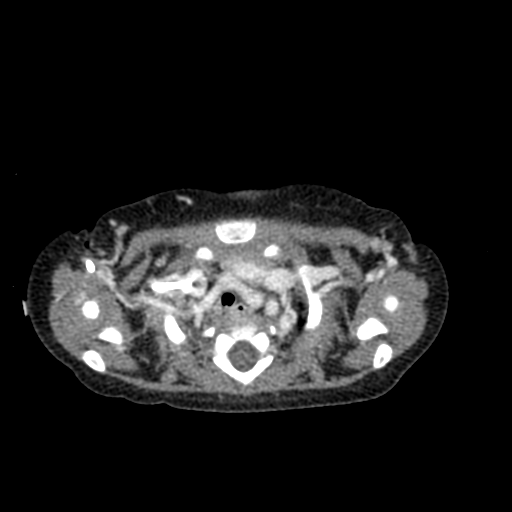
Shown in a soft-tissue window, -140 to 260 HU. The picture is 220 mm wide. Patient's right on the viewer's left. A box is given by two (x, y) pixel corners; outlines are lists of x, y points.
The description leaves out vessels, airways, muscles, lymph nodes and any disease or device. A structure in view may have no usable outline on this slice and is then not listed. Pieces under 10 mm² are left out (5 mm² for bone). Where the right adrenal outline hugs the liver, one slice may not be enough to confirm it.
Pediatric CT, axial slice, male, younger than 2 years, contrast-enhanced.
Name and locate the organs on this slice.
[{"structure": "spinal canal", "location": ["(230, 341)-(256, 371)"]},
{"structure": "esophagus", "location": ["(231, 302)-(246, 313)"]},
{"structure": "skeleton", "location": ["(82, 301)-(99, 318)", "(83, 350)-(104, 371)", "(99, 327)-(122, 344)", "(164, 311)-(185, 344)", "(196, 248)-(212, 259)", "(203, 328)-(213, 336)", "outline (245, 326) (254, 327) (255, 330) (253, 333) (255, 335) (263, 332) (269, 341) (268, 346) (262, 353) (247, 339) (236, 340) (226, 352) (226, 357) (232, 366) (240, 372) (246, 372) (263, 357) (268, 355) (272, 356) (271, 362) (246, 384) (223, 371) (215, 364) (213, 360) (215, 355) (216, 338) (220, 334) (230, 335) (233, 328) (241, 328)", "(216, 222)-(255, 243)", "(264, 245)-(277, 256)", "(270, 326)-(276, 333)", "outline (302, 266) (308, 266) (313, 269) (316, 277) (313, 278) (315, 283) (311, 284) (310, 289) (312, 292) (320, 294) (319, 299) (322, 306) (321, 317) (319, 323) (313, 328) (306, 327) (308, 322) (309, 302) (306, 289) (301, 277) (298, 274) (299, 268)", "(357, 318)-(387, 340)", "(373, 344)-(391, 367)", "(384, 296)-(397, 311)"]},
{"structure": "outer skin contour", "location": ["outline (294, 183) (329, 186) (391, 212) (437, 256) (443, 267) (448, 286) (443, 323) (425, 352) (381, 395) (350, 404) (265, 413) (214, 413) (137, 403) (87, 387) (46, 348) (34, 330) (26, 308) (28, 278) (36, 257) (55, 237) (83, 228) (119, 206) (166, 190)"]}]